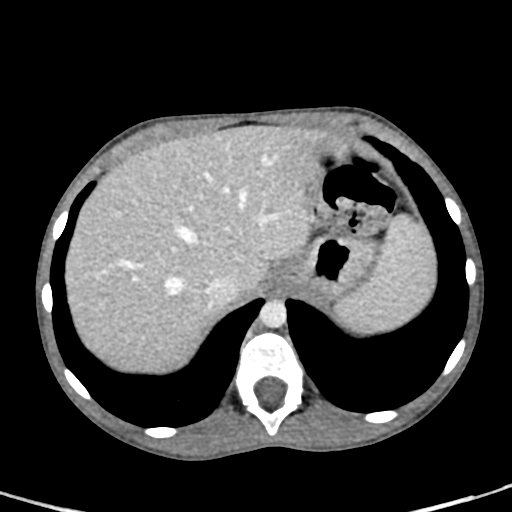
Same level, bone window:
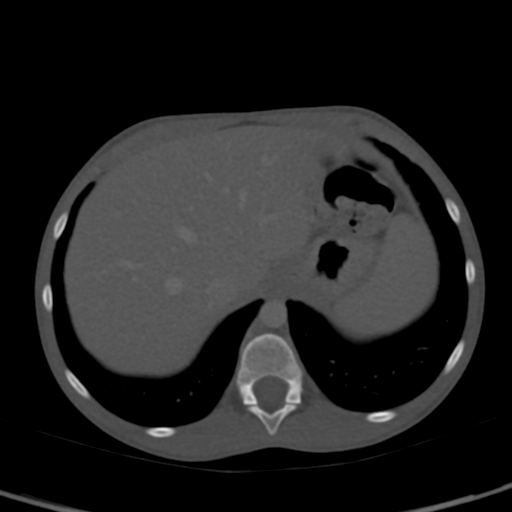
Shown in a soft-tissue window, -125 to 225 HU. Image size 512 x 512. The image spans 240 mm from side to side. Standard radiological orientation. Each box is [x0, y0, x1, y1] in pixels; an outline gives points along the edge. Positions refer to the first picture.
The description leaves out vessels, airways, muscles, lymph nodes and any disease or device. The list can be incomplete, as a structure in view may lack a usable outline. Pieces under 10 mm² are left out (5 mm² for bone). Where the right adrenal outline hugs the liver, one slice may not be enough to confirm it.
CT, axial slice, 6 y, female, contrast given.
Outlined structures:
Right lung at outline 90,184 92,187 79,206 67,243 63,259 63,288 73,331 79,343 102,366 124,376 162,378 177,374 191,364 214,329 229,314 255,300 262,301 239,344 231,379 217,404 196,421 174,427 146,427 119,417 91,395 60,352 52,317 52,259 74,201. Liver: outline 248,125 329,132 312,152 306,169 307,241 293,257 277,257 271,261 256,291 223,308 205,327 187,359 177,369 150,374 111,368 89,351 80,339 66,290 66,254 84,202 113,167 137,152 176,138. Vertebral canal: [254, 376, 285, 404]. The esophagus is at [265, 259, 300, 295]. The left lung is at outline 373,140 389,145 417,165 441,195 463,245 467,313 459,340 428,387 412,399 388,409 353,411 331,401 306,370 290,334 286,303 290,300 302,302 323,316 344,338 352,342 369,342 398,332 417,320 432,305 440,283 436,242 420,204 394,160 383,153. The stomach is at outline 318,234 373,239 377,244 375,259 365,277 332,302 299,294 303,275 303,252. Large bowel at outline 328,142 342,142 359,148 376,159 394,181 399,191 397,208 377,234 359,236 311,229 306,197 307,173 316,150. Spleen at outline 402,213 425,230 433,246 436,259 433,293 416,315 398,327 370,334 357,333 334,317 332,307 372,273 390,221. Bone at [42, 284, 51, 311]; [53, 212, 67, 239]; [65, 370, 89, 398]; [146, 427, 175, 437]; outline 265,333 275,334 286,341 301,370 301,401 281,420 273,434 268,432 262,421 244,404 236,383 243,349 256,336 with a hole 269,374 283,379 288,384 284,405 272,414 258,406 252,389 256,380; [366, 411, 395, 423]; [444, 341, 464, 373]; [446, 198, 460, 223]; [466, 260, 475, 283]. Body surface (skin): outline 321,106 361,108 392,123 419,147 461,203 479,256 482,292 475,337 460,374 444,396 412,425 383,440 351,449 306,451 273,447 220,459 193,461 156,455 109,433 88,417 63,388 48,355 40,323 37,285 44,243 50,222 68,189 105,143 146,120 183,114.